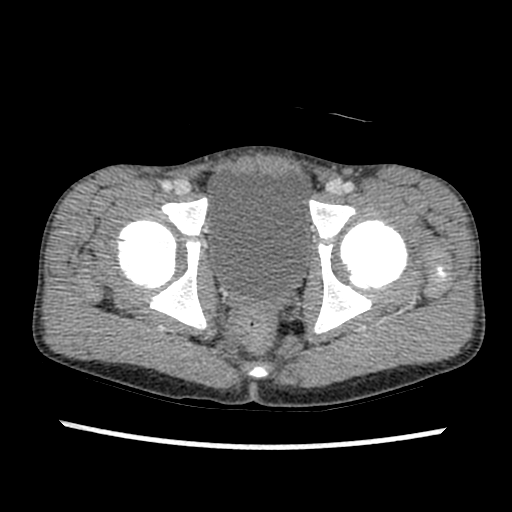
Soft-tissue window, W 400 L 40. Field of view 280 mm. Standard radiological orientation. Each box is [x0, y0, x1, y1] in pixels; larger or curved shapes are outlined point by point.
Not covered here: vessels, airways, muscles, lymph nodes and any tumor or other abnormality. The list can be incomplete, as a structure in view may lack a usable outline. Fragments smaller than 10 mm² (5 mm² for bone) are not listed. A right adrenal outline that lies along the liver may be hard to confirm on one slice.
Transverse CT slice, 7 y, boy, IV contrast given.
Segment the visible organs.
| Organ or tissue | Where |
|---|---|
| Bladder | outline 226,171 267,175 299,172 309,177 309,262 299,289 282,305 268,309 243,307 231,302 218,284 208,238 208,183 215,173 |
| Rectum | [228, 310, 277, 355] |
| Head of the right femur | outline 139,221 153,222 163,226 174,241 173,272 158,285 144,286 134,283 122,269 118,250 120,233 127,225 |
| Head of the left femur | outline 367,221 382,222 393,229 401,238 406,253 405,264 400,274 384,285 371,288 357,285 350,279 341,256 342,243 348,232 |
| Remaining bones | outline 188,241 198,241 200,243 200,254 197,261 196,292 206,323 203,328 186,324 150,307 153,296 178,280 187,271 188,252 186,243; [162, 197, 207, 235]; [250, 367, 266, 376]; [309, 200, 355, 239]; outline 321,243 325,246 332,245 330,267 336,279 365,296 371,302 371,305 369,309 338,326 317,333 314,328 322,306 324,289 321,274 322,267 318,251 318,246 |
| Body surface (skin) | outline 243,146 276,146 347,164 398,164 423,170 450,184 466,202 479,239 485,325 483,339 475,355 457,369 388,393 340,405 302,408 223,405 161,397 77,371 45,356 36,345 32,317 42,235 50,212 61,195 82,177 107,166 176,164 |